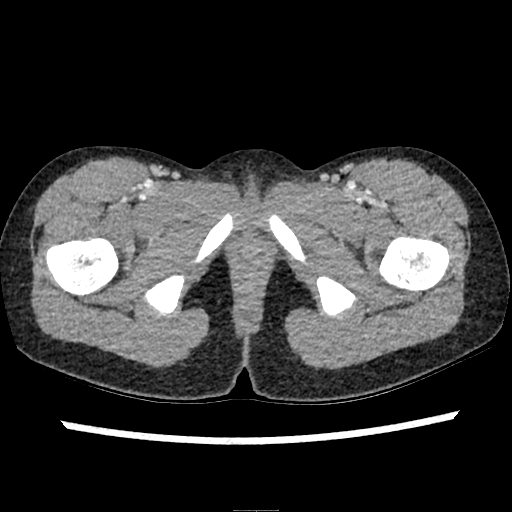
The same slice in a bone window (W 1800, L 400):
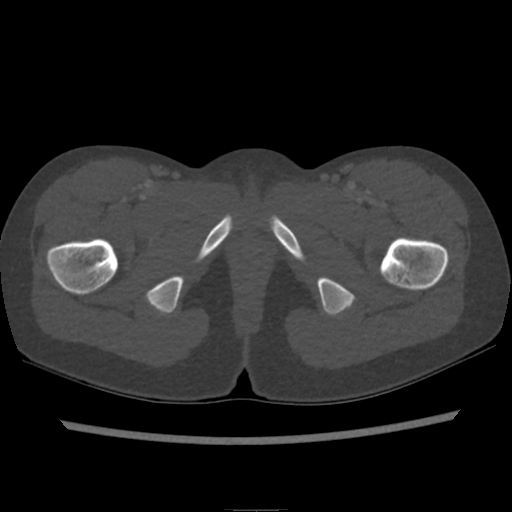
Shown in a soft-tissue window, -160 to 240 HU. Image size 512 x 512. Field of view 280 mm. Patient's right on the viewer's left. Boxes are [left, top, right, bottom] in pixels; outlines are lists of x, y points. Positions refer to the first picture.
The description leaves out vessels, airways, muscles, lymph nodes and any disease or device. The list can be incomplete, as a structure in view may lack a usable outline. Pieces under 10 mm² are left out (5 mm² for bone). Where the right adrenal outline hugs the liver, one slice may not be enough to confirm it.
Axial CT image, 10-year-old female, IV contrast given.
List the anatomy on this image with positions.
[{"structure": "upper right femur", "location": ["outline 96,238 106,240 113,247 118,262 116,273 103,286 91,293 79,294 66,291 58,284 48,268 46,263 47,250 69,241 88,241"], "area": "area 9.4 cm²"},
{"structure": "upper left femur", "location": ["outline 399,236 436,242 447,250 447,265 440,278 432,286 418,289 404,288 388,282 380,273 380,263 390,243"], "area": "area 8.6 cm²"},
{"structure": "remaining bones", "location": ["outline 174,275 183,277 182,288 177,300 177,304 174,309 169,313 161,313 149,303 145,296 146,292 156,284", "outline 226,214 229,214 232,218 232,228 229,233 221,243 209,254 199,261 196,261 200,248 209,231", "outline 273,215 277,216 294,233 304,256 304,259 302,261 295,258 278,241 274,235 270,228 269,222 269,219", "outline 323,276 342,285 355,297 352,304 348,308 342,310 335,315 330,315 324,311 321,303 316,282 318,278"]},
{"structure": "body surface (skin)", "location": ["outline 90,146 138,148 191,166 245,149 275,152 305,167 318,166 359,150 390,146 413,147 441,156 456,166 483,198 510,261 510,298 499,328 483,346 441,371 382,394 330,404 278,403 260,396 246,383 240,383 218,397 170,403 115,394 44,369 32,362 18,346 1,298 1,226 26,185 41,168 66,152"]}]